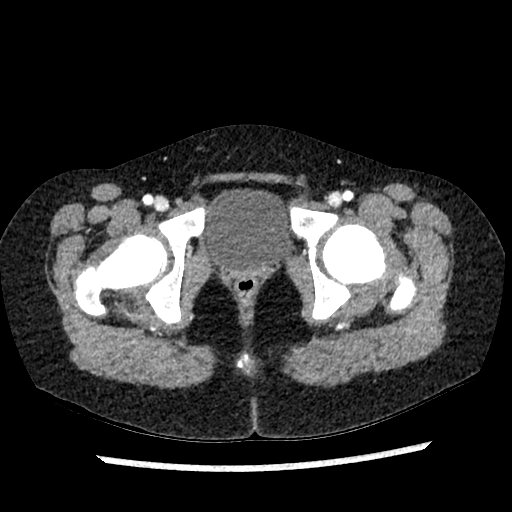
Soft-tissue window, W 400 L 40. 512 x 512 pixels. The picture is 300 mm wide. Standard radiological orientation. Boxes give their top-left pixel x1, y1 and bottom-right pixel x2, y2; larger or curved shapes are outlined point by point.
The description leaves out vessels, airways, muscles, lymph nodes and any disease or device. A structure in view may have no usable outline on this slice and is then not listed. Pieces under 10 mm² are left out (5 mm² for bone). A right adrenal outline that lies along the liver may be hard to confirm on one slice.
Pediatric CT, axial slice, 9 y, female, IV contrast given.
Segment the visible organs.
- Urinary bladder: outline [231, 190, 260, 190, 275, 194, 282, 200, 291, 242, 291, 249, 286, 255, 260, 269, 243, 273, 229, 271, 215, 262, 207, 243, 208, 208, 218, 195]; 20.3 cm²
- Rectum: x1=234 y1=277 x2=256 y2=307; 1.6 cm²
- Uterus and cervix: x1=241 y1=269 x2=266 y2=276
- Right proximal femur: outline [135, 235, 149, 236, 161, 244, 166, 256, 164, 269, 143, 284, 101, 289, 97, 298, 104, 308, 103, 312, 88, 313, 76, 299, 78, 276, 88, 268, 98, 267, 125, 239]; 12.6 cm²
- Left femoral head: outline [352, 224, 362, 226, 368, 230, 383, 251, 384, 269, 382, 274, 374, 280, 357, 283, 341, 281, 329, 271, 324, 262, 324, 248, 329, 238, 341, 227]; x1=391 y1=276 x2=414 y2=309; 11.6 cm²
- Other bones: outline [197, 208, 203, 208, 204, 210, 204, 223, 202, 231, 196, 236, 191, 236, 184, 248, 184, 269, 179, 294, 181, 316, 178, 321, 167, 323, 157, 315, 146, 299, 150, 288, 167, 275, 174, 266, 175, 258, 172, 247, 168, 239, 160, 231, 159, 225]; outline [294, 207, 330, 213, 337, 217, 333, 226, 320, 236, 315, 245, 315, 264, 328, 279, 340, 284, 343, 282, 350, 296, 331, 315, 324, 319, 316, 319, 312, 316, 315, 290, 309, 263, 309, 246, 307, 240, 303, 236, 298, 235, 292, 228, 290, 211]
- Skin surface: outline [239, 124, 292, 130, 389, 166, 437, 176, 459, 188, 477, 205, 501, 245, 503, 275, 487, 349, 479, 367, 467, 380, 407, 411, 353, 431, 293, 441, 251, 437, 221, 443, 151, 435, 58, 399, 37, 385, 22, 358, 1, 298, 1, 231, 20, 206, 39, 186, 64, 172, 108, 168, 199, 132]